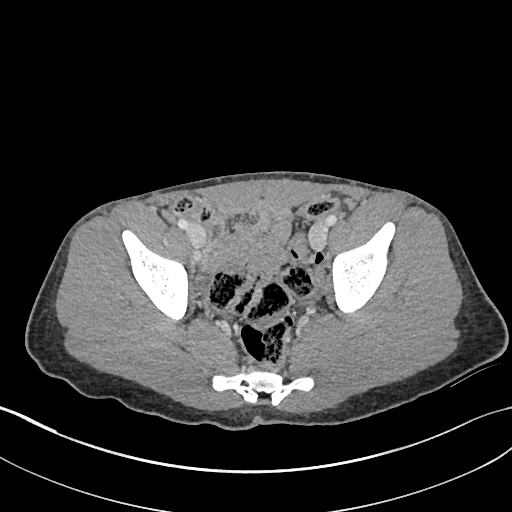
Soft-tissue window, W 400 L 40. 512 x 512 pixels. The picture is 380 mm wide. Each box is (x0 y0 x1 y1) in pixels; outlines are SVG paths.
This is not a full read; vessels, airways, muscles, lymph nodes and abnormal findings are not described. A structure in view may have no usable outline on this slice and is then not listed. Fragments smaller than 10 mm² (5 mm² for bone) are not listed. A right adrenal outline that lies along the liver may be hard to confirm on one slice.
Axial CT image, 15 y, boy, with contrast.
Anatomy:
[{"structure": "large intestine", "location": ["(169 195 214 223)", "outline M299 230L305 233L307 248L311 252L321 250L327 256L322 281L310 299L264 325L222 315L207 304L206 287L214 271L223 269L273 275L284 260L291 237Z", "(296 196 341 220)"]},
{"structure": "small intestine", "location": ["outline M259 206L287 207L294 216L284 246L285 253L277 269L273 273L227 267L206 269L205 254L210 229L219 209Z"]},
{"structure": "rectum", "location": ["(238 312 294 371)"]},
{"structure": "bones", "location": ["outline M125 230L134 234L150 251L182 265L187 275L188 295L185 312L179 319L175 320L160 310L138 283L122 239V233Z", "outline M252 372L274 373L281 377V384L283 386L301 378H310L313 385L308 390L292 389L276 405L272 403L271 395L273 393L271 391H259L253 387L251 389L257 397L256 400L252 402L244 399V397L233 388L220 391L213 387V379L215 376L230 378L238 374L242 373L247 375Z", "outline M388 222H391L395 229L387 248L386 269L381 281L361 307L352 312L342 311L335 300L333 287L332 265L335 258L341 253L368 242Z"]},
{"structure": "skin surface", "location": ["outline M253 172H309L337 176L407 192L436 208L453 228L481 286L509 330L510 341L505 351L496 360L455 383L359 421L322 426L276 423L239 430L175 423L136 411L113 399L89 397L38 366L26 347L28 318L58 248L83 216L115 200L188 182Z"]}]